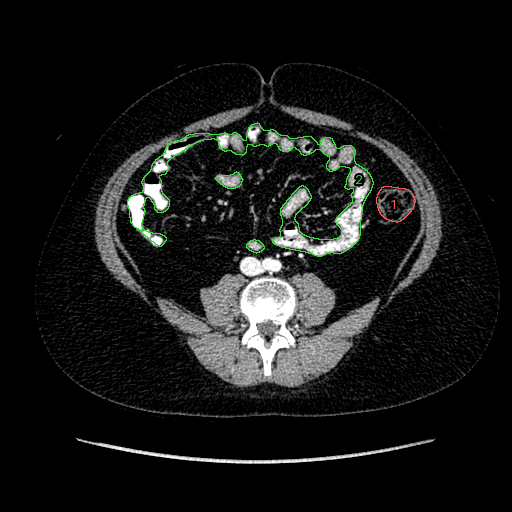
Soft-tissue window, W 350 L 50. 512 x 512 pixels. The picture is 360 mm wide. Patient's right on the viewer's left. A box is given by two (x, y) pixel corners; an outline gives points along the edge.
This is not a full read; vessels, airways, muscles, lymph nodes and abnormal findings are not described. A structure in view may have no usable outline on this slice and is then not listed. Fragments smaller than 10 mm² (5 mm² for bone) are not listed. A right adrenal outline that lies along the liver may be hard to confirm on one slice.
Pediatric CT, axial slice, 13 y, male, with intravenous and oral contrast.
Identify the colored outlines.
1: large intestine
2: small intestine
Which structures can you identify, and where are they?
The small intestine is at outline (257, 122) (264, 130) (273, 129) (290, 138) (311, 136) (319, 144) (323, 138) (330, 137) (337, 148) (343, 145) (354, 148) (355, 162) (367, 170) (373, 184) (362, 206) (359, 238) (351, 247) (341, 253) (317, 256) (272, 242) (280, 235) (280, 208) (299, 186) (305, 186) (311, 198) (294, 218) (303, 234) (319, 239) (332, 239) (341, 234) (335, 219) (352, 201) (350, 195) (353, 191) (344, 187) (350, 169) (340, 166) (329, 171) (326, 168) (329, 157) (319, 149) (303, 155) (294, 147) (282, 151) (275, 143) (268, 146) (248, 144) (242, 155) (222, 150) (213, 138) (192, 144) (172, 157) (167, 162) (166, 173) (159, 176) (161, 190) (169, 199) (168, 208) (157, 212) (148, 197) (144, 202) (141, 225) (149, 232) (164, 235) (164, 243) (161, 246) (155, 244) (132, 225) (127, 200) (142, 191) (143, 177) (168, 143) (194, 133) (236, 132) (245, 140) (248, 127); outline (236, 171) (240, 174) (243, 179) (241, 184) (235, 188) (227, 188) (215, 179) (215, 177) (219, 174) (229, 175); (246, 239)-(264, 253). The large intestine is at outline (383, 186) (405, 188) (411, 191) (414, 196) (415, 202) (413, 208) (400, 221) (396, 222) (386, 219) (380, 214) (378, 210) (376, 197) (379, 190). Bones: outline (262, 278) (272, 278) (285, 282) (291, 287) (294, 296) (292, 312) (282, 323) (294, 341) (292, 345) (289, 343) (287, 347) (280, 347) (276, 350) (270, 362) (271, 373) (269, 375) (264, 374) (264, 363) (259, 351) (242, 342) (245, 333) (250, 328) (249, 318) (241, 308) (242, 294) (250, 283) with a hole (268, 319) (282, 325) (277, 332) (280, 335) (273, 338) (268, 348) (263, 344) (255, 325) (257, 322). The skin surface is at outline (220, 62) (247, 64) (264, 74) (293, 62) (341, 68) (366, 78) (395, 97) (431, 135) (458, 176) (483, 225) (499, 278) (499, 307) (491, 338) (475, 365) (449, 388) (398, 409) (347, 417) (165, 415) (120, 407) (90, 393) (71, 380) (51, 357) (36, 320) (36, 270) (48, 232) (82, 164) (106, 129) (140, 97) (181, 72).